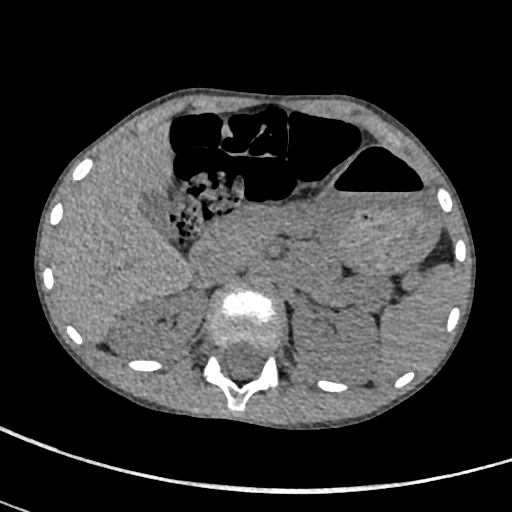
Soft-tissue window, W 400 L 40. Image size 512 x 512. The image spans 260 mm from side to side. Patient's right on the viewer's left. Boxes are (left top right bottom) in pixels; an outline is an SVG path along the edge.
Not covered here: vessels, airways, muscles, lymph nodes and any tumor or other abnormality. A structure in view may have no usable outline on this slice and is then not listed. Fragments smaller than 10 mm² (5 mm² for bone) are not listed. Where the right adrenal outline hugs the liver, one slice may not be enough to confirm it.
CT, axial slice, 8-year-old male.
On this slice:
- Liver: outline M163 122L168 125L165 185L160 189L142 191L135 200L134 208L159 237L183 256L190 267L191 280L175 293L128 307L115 318L104 340L94 343L77 330L58 293L54 269L58 229L70 197L97 163L127 138Z
- Right kidney: outline M188 290L204 291L208 298L207 307L200 325L180 348L169 355L154 359H131L111 348L108 338L112 328L126 312L141 304L171 298Z
- Large intestine: outline M291 110L354 122L363 131V142L321 184L301 189L277 204L245 203L206 225L187 248L177 246L166 194L170 159L186 148L198 146L218 147L240 155L285 159Z
- Small intestine: outline M266 105L282 106L287 111L285 157L230 152L220 146L207 145H193L173 154L168 153L169 122L173 117L199 112H242Z
- Duodenum: outline M248 205L280 207V228L268 225H248L232 231L221 243L217 262L225 273L234 277L221 284L206 288L192 287L194 270L189 259L191 248L209 226Z
- Pancreas: outline M253 227L272 228L278 230L280 233L266 247L265 258L262 261L236 274L226 271L220 262V253L226 240L240 230Z; outline M293 241L317 243L339 265L341 274L345 277L362 276L390 280L394 284V294L376 312L353 304L330 307L315 300L284 270V253L288 244Z
- Spinal canal: outline M241 340L251 342L257 348L262 358V366L260 371L256 376L248 380H238L230 377L226 373L222 364V356L226 348L230 344Z
- Stomach: outline M374 143L395 148L422 170L442 219L441 232L431 252L415 266L395 275L360 272L336 258L318 239L290 237L282 231L283 210L287 203L299 199L316 202L340 169L359 150Z
- Left kidney: outline M305 303L333 312L354 308L372 318L377 331V358L368 382L350 384L323 379L304 365L294 344L293 313L299 305Z
- Spleen: outline M444 262L455 272V286L449 309L436 337L409 370L386 385H375L373 379L380 360L383 312L386 307L401 302L410 293L401 285L403 276L412 270L422 272Z
- Bones: (44 269 53 287); (50 205 61 223); (68 327 81 342); (73 160 91 179); (131 360 158 371); outline M211 359H214L217 362L221 374L238 388H242L256 380L261 375L266 363L271 359L275 364L277 378L276 383L264 389L255 391L246 400L241 409H232L228 405V400L223 390L215 383L209 381L206 377L205 370Z; outline M240 292H252L266 298L271 304L272 313L265 320H262L255 315H249L244 313L234 315L226 313L224 310L225 299L232 294H237Z; (319 381 344 391); (396 373 412 386); (438 190 451 210); (448 309 458 329); (456 242 465 259)
- Skin surface: outline M188 88H216L269 96L337 94L359 98L403 124L442 168L461 202L473 241V298L465 327L450 356L440 370L411 396L376 417L354 425L308 431L275 429L142 407L103 386L63 348L44 315L34 274L38 224L50 191L70 161L125 116L151 100Z